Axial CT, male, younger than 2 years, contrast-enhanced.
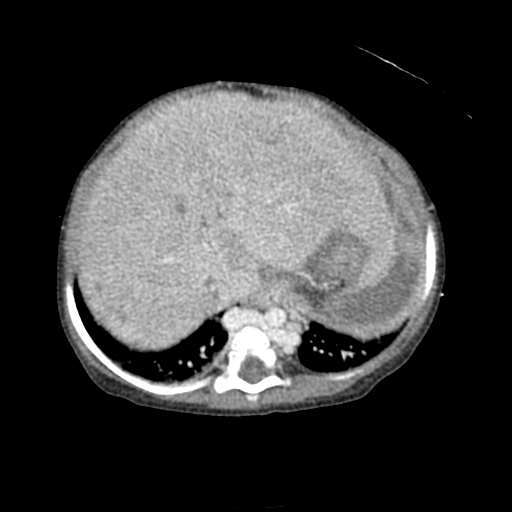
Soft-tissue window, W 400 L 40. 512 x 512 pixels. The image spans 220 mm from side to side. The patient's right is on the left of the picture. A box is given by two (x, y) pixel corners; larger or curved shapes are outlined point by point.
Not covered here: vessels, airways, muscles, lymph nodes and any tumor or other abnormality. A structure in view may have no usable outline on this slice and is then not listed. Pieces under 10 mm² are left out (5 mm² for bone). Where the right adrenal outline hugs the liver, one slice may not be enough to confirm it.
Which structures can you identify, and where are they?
Right lung at outline (79, 296) (93, 320) (130, 351) (147, 353) (169, 349) (187, 338) (208, 320) (216, 322) (226, 333) (227, 338) (222, 347) (212, 353) (207, 353) (206, 348) (201, 346) (198, 353) (199, 365) (188, 375) (180, 379) (172, 377) (151, 379) (130, 371) (118, 358) (106, 353) (95, 342) (78, 310). Liver: outline (214, 91) (245, 94) (266, 103) (279, 100) (297, 102) (336, 126) (356, 148) (383, 193) (395, 231) (394, 260) (379, 281) (370, 287) (360, 287) (359, 279) (370, 255) (370, 246) (359, 235) (341, 227) (335, 228) (297, 272) (264, 262) (256, 274) (259, 284) (256, 289) (209, 315) (179, 341) (159, 348) (134, 347) (100, 321) (80, 286) (77, 251) (86, 199) (109, 161) (151, 119) (179, 102). Spinal canal: (242, 357)-(264, 383). The stomach is at outline (336, 230) (343, 230) (356, 236) (368, 247) (355, 283) (344, 283) (320, 298) (305, 298) (279, 293) (261, 281) (258, 273) (265, 264) (291, 276) (298, 274). Esophagus: (262, 294)-(277, 305). Left lung: outline (313, 322) (362, 341) (378, 339) (386, 335) (390, 338) (377, 354) (358, 365) (339, 371) (314, 371) (304, 366) (298, 357) (298, 348) (302, 335). Spleen at outline (379, 175) (385, 177) (400, 195) (415, 224) (421, 244) (423, 272) (419, 294) (404, 322) (389, 333) (362, 336) (332, 326) (323, 317) (320, 307) (330, 294) (345, 286) (352, 285) (363, 290) (374, 287) (394, 265) (396, 228). Skeleton: outline (68, 286) (71, 289) (77, 314) (85, 331) (101, 353) (122, 372) (151, 385) (163, 387) (179, 387) (203, 381) (205, 383) (189, 391) (183, 391) (173, 394) (159, 394) (135, 385) (118, 375) (100, 360) (86, 345) (76, 330) (68, 309); outline (245, 327) (257, 328) (265, 335) (269, 343) (268, 347) (275, 355) (275, 360) (271, 366) (268, 366) (261, 358) (252, 354) (249, 350) (240, 362) (236, 373) (237, 376) (249, 384) (256, 384) (272, 375) (283, 382) (289, 382) (266, 387) (259, 392) (259, 396) (254, 402) (248, 400) (246, 392) (239, 388) (230, 388) (218, 392) (214, 387) (217, 378) (221, 376) (226, 378) (228, 376) (229, 353) (232, 350) (231, 343) (234, 338) (232, 334) (235, 334); (337, 372)-(354, 380); (424, 229)-(435, 296). The outer skin contour is at outline (220, 80) (292, 86) (330, 98) (407, 160) (435, 206) (443, 233) (445, 275) (433, 320) (407, 360) (356, 399) (307, 410) (247, 416) (200, 415) (147, 407) (115, 396) (96, 384) (82, 366) (66, 335) (58, 302) (57, 248) (66, 203) (81, 169) (108, 133) (145, 102) (177, 88).